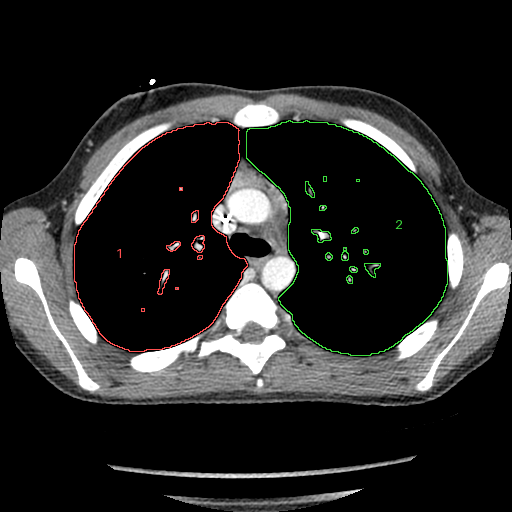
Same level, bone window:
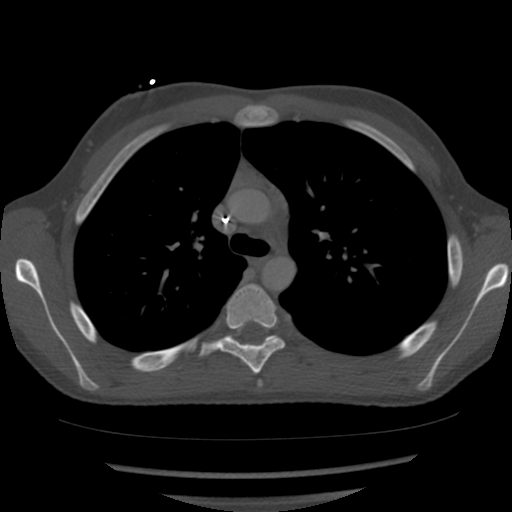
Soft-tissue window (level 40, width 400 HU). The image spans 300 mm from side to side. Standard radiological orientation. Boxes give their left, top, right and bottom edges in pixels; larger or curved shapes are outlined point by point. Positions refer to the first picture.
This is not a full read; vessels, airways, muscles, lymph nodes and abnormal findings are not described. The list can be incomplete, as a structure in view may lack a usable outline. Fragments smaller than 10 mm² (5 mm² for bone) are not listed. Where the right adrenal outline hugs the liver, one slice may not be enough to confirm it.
Transverse CT slice, male aged 14.
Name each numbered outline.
1: right lung
2: left lung
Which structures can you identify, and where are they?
| Structure | Location |
|---|---|
| Right lung | outline (206, 122) (228, 122) (239, 130) (239, 160) (223, 198) (211, 212) (211, 224) (226, 236) (231, 251) (244, 258) (247, 266) (208, 327) (170, 347) (129, 351) (110, 343) (99, 333) (78, 298) (74, 281) (74, 244) (78, 230) (114, 177) (142, 147) (166, 132) with a hole (200, 235) (204, 237) (204, 247) (198, 252) (191, 244) with a hole (175, 241) (180, 244) (169, 250) (166, 246) with a hole (165, 269) (169, 273) (159, 294) (159, 281); 96.0 cm² |
| Spinal canal | left=238, top=322, right=264, bottom=346 |
| Left lung | outline (288, 120) (327, 122) (376, 142) (421, 181) (441, 214) (447, 260) (447, 284) (443, 296) (422, 323) (384, 351) (350, 355) (326, 349) (298, 329) (292, 315) (278, 300) (298, 271) (288, 250) (290, 208) (280, 189) (246, 158) (246, 131) with a hole (306, 181) (314, 193) (313, 197) (305, 190) with a hole (312, 229) (327, 231) (331, 238) (319, 242) with a hole (365, 263) (380, 264) (374, 269) (374, 277) (365, 268); 109.4 cm² |
| Esophagus | left=251, top=258, right=266, bottom=269 |
| Bones | outline (18, 258) (28, 259) (36, 267) (41, 290) (53, 322) (67, 342) (84, 372) (98, 386) (97, 388) (92, 390) (85, 388) (80, 384) (78, 373) (72, 358) (63, 342) (56, 335) (51, 327) (40, 297) (32, 287) (19, 282) (15, 278) (14, 266); outline (71, 302) (78, 305) (91, 322) (95, 330) (94, 342) (89, 341) (75, 324) (70, 312); outline (163, 125) (166, 126) (165, 129) (142, 144) (126, 159) (105, 186) (85, 217) (80, 222) (77, 222) (75, 215) (82, 199) (115, 156) (123, 147) (139, 135) (148, 130); outline (195, 338) (197, 340) (195, 343) (195, 348) (193, 350) (189, 350) (186, 348) (181, 349) (176, 354) (175, 358) (160, 370) (149, 372) (140, 371) (132, 365) (132, 360) (136, 356) (146, 352) (156, 352) (172, 348); outline (227, 335) (230, 335) (241, 344) (250, 343) (256, 345) (260, 344) (267, 336) (275, 335) (285, 344) (282, 348) (276, 350) (269, 356) (262, 368) (257, 373) (254, 373) (237, 356) (226, 351) (217, 349) (205, 355) (199, 355) (202, 343) (215, 341); left=225, top=283, right=277, bottom=330; left=235, top=105, right=277, bottom=126; outline (348, 120) (354, 120) (369, 125) (387, 136) (401, 148) (412, 162) (414, 168) (411, 169) (389, 149) (369, 135) (348, 126) (345, 123); outline (430, 322) (436, 323) (436, 328) (431, 337) (415, 353) (406, 357) (400, 357) (402, 353) (400, 344) (402, 341) (418, 328); outline (496, 263) (505, 263) (508, 266) (508, 278) (505, 285) (500, 288) (490, 290) (479, 301) (462, 333) (440, 360) (433, 375) (431, 385) (426, 389) (419, 389) (417, 385) (426, 376) (437, 356) (451, 343) (463, 325) (480, 290) (485, 274); left=448, top=235, right=463, bottom=286 |
| Skin surface | outline (183, 82) (244, 89) (350, 86) (386, 95) (415, 113) (440, 139) (468, 183) (510, 215) (510, 300) (487, 359) (439, 397) (403, 406) (317, 401) (108, 404) (72, 397) (43, 377) (19, 349) (1, 299) (1, 214) (17, 199) (45, 185) (65, 164) (95, 121) (116, 101) (149, 88) |